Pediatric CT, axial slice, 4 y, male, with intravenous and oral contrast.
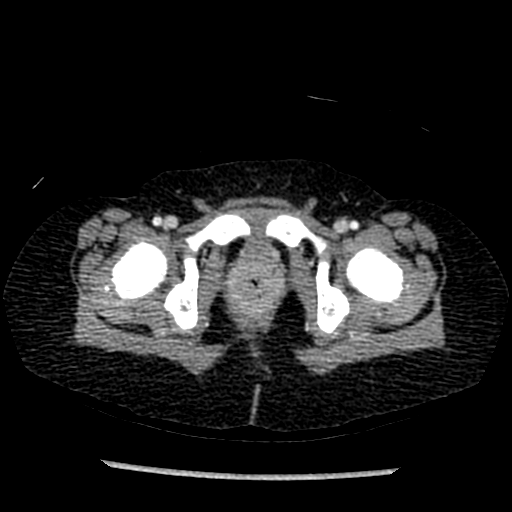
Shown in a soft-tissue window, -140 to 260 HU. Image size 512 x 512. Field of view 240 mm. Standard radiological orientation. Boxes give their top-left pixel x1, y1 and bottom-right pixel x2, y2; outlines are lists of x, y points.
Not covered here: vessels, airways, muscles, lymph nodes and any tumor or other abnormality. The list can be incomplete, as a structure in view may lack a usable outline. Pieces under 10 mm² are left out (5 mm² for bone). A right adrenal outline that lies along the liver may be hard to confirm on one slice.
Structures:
- Right proximal femur: outline [136, 244, 148, 244, 158, 248, 165, 258, 165, 273, 159, 284, 149, 293, 136, 299, 124, 299, 117, 293, 114, 287, 112, 272, 118, 260]
- Rectum: outline [242, 260, 254, 260, 269, 264, 279, 272, 283, 280, 283, 291, 275, 310, 266, 321, 259, 325, 247, 325, 235, 319, 226, 302, 224, 287, 227, 277, 233, 266]
- Prostate: outline [250, 239, 266, 239, 270, 241, 275, 247, 278, 257, 273, 261, 267, 261, 257, 255, 241, 255, 240, 250, 244, 242]
- Left proximal femur: outline [362, 246, 377, 248, 386, 252, 402, 269, 403, 283, 396, 300, 391, 302, 376, 300, 358, 291, 348, 281, 346, 264, 352, 254]
- Other bones: outline [187, 257, 194, 259, 198, 272, 196, 298, 197, 320, 194, 326, 187, 329, 182, 329, 176, 323, 173, 315, 164, 307, 164, 304, 170, 291, 176, 284, 181, 283, 184, 280, 184, 260]; outline [226, 214, 236, 215, 243, 219, 249, 227, 249, 233, 238, 235, 224, 244, 218, 244, 209, 238, 203, 241, 194, 251, 189, 246, 186, 240, 187, 238, 201, 231, 217, 217]; outline [280, 215, 288, 215, 300, 220, 312, 234, 319, 238, 325, 244, 325, 247, 322, 251, 320, 253, 315, 243, 307, 236, 302, 237, 297, 245, 289, 246, 277, 237, 268, 235, 266, 233, 267, 225, 270, 221]; outline [321, 261, 326, 262, 328, 265, 327, 280, 329, 284, 332, 287, 336, 287, 340, 290, 346, 297, 349, 304, 349, 311, 329, 333, 322, 330, 317, 323, 318, 296, 316, 275, 318, 271, 318, 265]
- Skin surface: outline [274, 159, 321, 162, 388, 196, 433, 203, 460, 219, 480, 239, 507, 282, 509, 300, 485, 367, 470, 386, 431, 403, 339, 427, 276, 433, 251, 428, 207, 430, 150, 419, 56, 386, 28, 367, 12, 332, 2, 301, 2, 287, 20, 250, 46, 218, 82, 198, 128, 194, 169, 170, 199, 164]